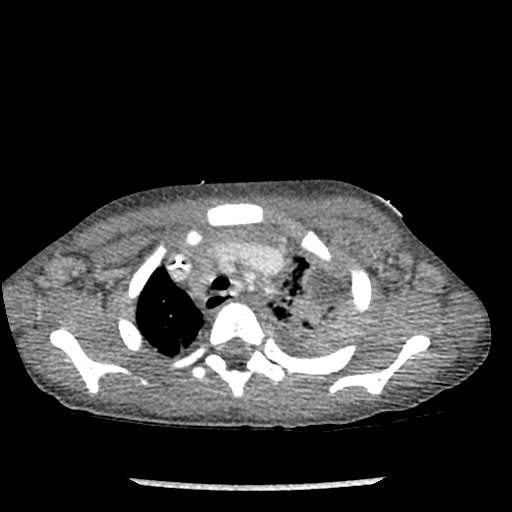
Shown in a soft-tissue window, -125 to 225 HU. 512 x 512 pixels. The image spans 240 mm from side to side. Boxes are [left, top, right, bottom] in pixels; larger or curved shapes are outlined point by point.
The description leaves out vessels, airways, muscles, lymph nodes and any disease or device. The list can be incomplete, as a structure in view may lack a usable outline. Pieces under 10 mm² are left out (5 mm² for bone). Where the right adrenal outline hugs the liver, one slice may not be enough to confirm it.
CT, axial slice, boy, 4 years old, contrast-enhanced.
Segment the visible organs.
The right lung is at outline 162,269 173,284 188,296 201,315 201,323 193,338 185,344 178,335 176,349 173,352 166,352 158,340 151,341 138,323 138,306 142,293 153,274. The esophagus is at [202, 292, 237, 310]. Vertebral canal: [221, 338, 249, 366]. The bone is at outline 59,329 64,329 69,332 76,340 82,351 92,361 115,365 123,368 127,372 105,372 97,379 97,391 90,391 71,358 61,348 51,342 50,335 52,332; [119, 319, 140, 350]; outline 161,246 165,251 159,263 151,272 139,292 135,296 130,297 128,293 129,286 135,273; [175, 349, 203, 366]; [187, 232, 200, 244]; [193, 368, 204, 378]; outline 270,338 282,352 298,359 326,356 349,346 353,346 354,350 341,368 326,374 290,372 286,367 281,366 283,376 276,381 263,373 252,371 243,385 241,395 238,396 234,395 230,385 206,363 208,356 216,355 224,361 226,371 249,372 247,363 253,354 258,351 270,363 278,366 279,364 269,358 264,351 265,345; [207, 204, 262, 225]; [210, 303, 263, 344]; [302, 232, 330, 259]; outline 416,335 425,336 429,340 428,346 424,350 412,354 394,371 387,379 379,393 373,394 363,385 348,385 334,392 330,391 330,388 340,378 353,375 376,373 387,369 397,359 406,342; [352, 271, 371, 310]. The body surface (skin) is at outline 308,178 347,182 386,200 415,235 476,294 487,313 490,343 481,364 466,379 404,411 353,423 283,430 192,429 103,419 65,407 34,381 1,303 1,283 47,245 103,205 141,190 199,182.